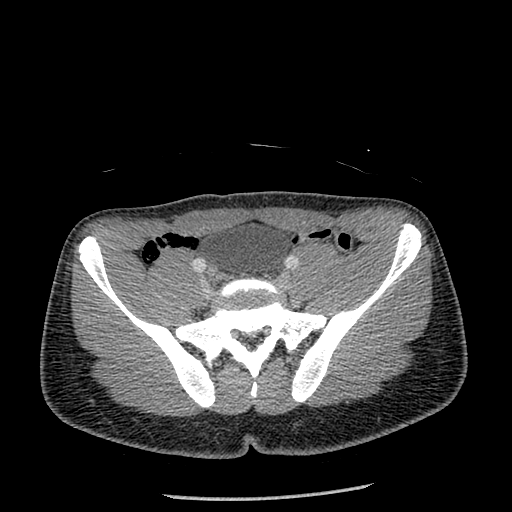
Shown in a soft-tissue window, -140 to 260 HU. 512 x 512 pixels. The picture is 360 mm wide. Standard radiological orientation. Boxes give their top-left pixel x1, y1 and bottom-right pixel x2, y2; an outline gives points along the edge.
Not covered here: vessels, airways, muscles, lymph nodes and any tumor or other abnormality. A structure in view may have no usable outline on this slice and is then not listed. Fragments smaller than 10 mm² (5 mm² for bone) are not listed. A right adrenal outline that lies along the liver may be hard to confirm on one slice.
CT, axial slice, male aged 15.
Structures:
[{"structure": "small intestine", "location": ["outline [168, 231, 182, 232, 196, 236, 199, 240, 197, 249, 167, 249, 155, 262, 151, 264, 143, 263, 140, 258, 140, 252, 143, 244, 148, 239, 162, 232]"]},
{"structure": "urinary bladder", "location": ["outline [250, 223, 278, 230, 289, 239, 287, 253, 276, 268, 256, 273, 235, 274, 214, 265, 204, 256, 200, 248, 201, 240]"]},
{"structure": "large intestine", "location": ["x1=207 y1=267 x2=229 y2=282", "outline [320, 227, 329, 227, 348, 232, 352, 238, 351, 251, 349, 253, 341, 252, 332, 240, 310, 240, 304, 241, 298, 245, 292, 245, 290, 237, 294, 233, 305, 230, 312, 230]"]},
{"structure": "bones", "location": ["outline [405, 224, 411, 224, 420, 233, 421, 244, 415, 257, 343, 336, 321, 381, 302, 401, 293, 398, 292, 383, 304, 355, 320, 337, 321, 328, 311, 330, 293, 349, 288, 349, 280, 337, 255, 376, 224, 346, 208, 361, 202, 349, 189, 341, 179, 340, 179, 344, 201, 363, 213, 384, 215, 398, 205, 407, 184, 389, 162, 349, 95, 282, 80, 260, 79, 252, 85, 238, 94, 238, 107, 279, 118, 299, 137, 318, 163, 326, 174, 335, 180, 326, 210, 318, 219, 310, 250, 310, 275, 302, 293, 312, 322, 315, 327, 321, 340, 312, 353, 310, 368, 299, 386, 278] with a hole [265, 325, 271, 328, 271, 332, 252, 352, 230, 333, 234, 328, 251, 331]", "x1=224 y1=279 x2=274 y2=293", "x1=251 y1=383 x2=257 y2=395"]},
{"structure": "skin surface", "location": ["outline [270, 190, 390, 198, 405, 202, 425, 215, 443, 251, 465, 332, 467, 370, 451, 402, 434, 415, 390, 435, 321, 455, 275, 456, 250, 451, 233, 459, 177, 457, 100, 439, 64, 422, 49, 406, 42, 392, 40, 347, 56, 267, 72, 229, 85, 217, 101, 210, 153, 206, 202, 194]"]}]